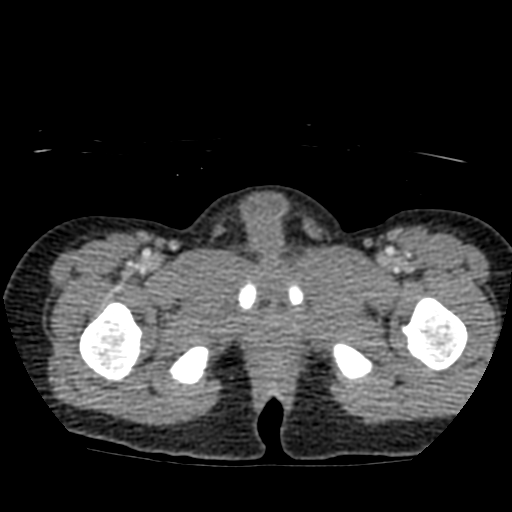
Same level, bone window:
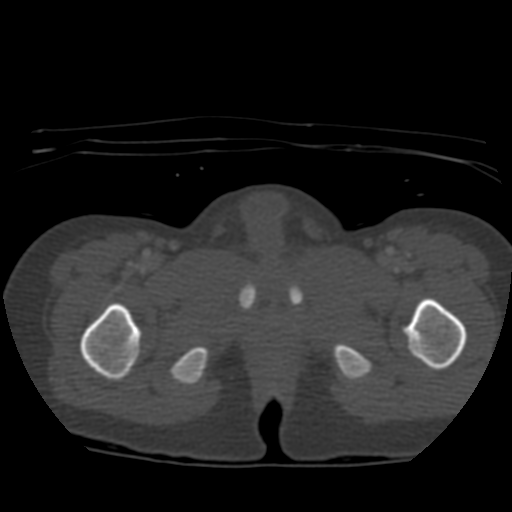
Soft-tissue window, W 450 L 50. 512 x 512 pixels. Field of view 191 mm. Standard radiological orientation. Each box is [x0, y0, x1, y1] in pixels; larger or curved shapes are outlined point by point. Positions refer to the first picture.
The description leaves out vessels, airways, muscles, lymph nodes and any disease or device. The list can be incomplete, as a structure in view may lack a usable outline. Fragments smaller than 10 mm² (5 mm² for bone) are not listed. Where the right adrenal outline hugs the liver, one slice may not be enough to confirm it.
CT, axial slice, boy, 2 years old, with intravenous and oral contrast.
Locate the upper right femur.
Outline 111,302 124,304 142,331 137,359 127,375 115,380 108,379 92,369 79,352 79,340 83,330.
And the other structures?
Gonads: [212, 220, 225, 236]; [300, 215, 325, 240]
Upper left femur: outline 424,297 432,297 440,302 464,323 467,331 467,341 461,354 451,365 440,370 427,367 412,355 406,347 406,337 401,331 402,327 410,321 416,304
Remaining bones: outline 196,346 202,346 208,352 203,373 199,379 193,383 190,384 180,382 172,376 170,369 180,357 188,350; [238, 283, 256, 309]; [289, 286, 302, 304]; outline 340,343 353,348 370,362 371,368 366,374 361,377 350,379 342,373 334,356 334,346
Body surface (skin): outline 260,185 278,185 302,192 353,226 374,224 413,209 444,209 473,216 510,239 511,272 506,303 510,302 510,307 489,359 456,414 416,453 398,459 305,460 274,445 254,457 239,461 145,453 90,439 72,430 56,415 34,383 2,306 1,292 22,256 36,240 64,222 86,216 122,216 168,224 182,223 226,194